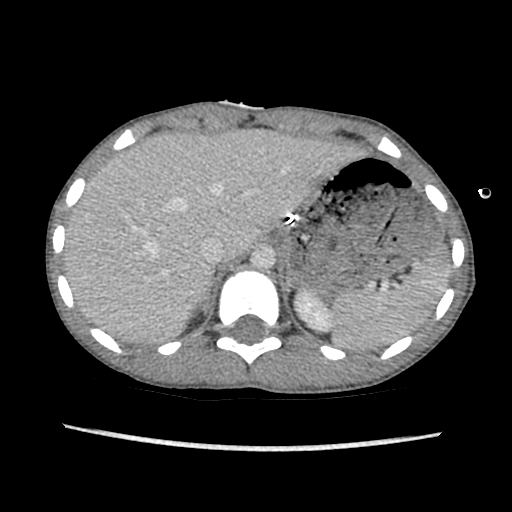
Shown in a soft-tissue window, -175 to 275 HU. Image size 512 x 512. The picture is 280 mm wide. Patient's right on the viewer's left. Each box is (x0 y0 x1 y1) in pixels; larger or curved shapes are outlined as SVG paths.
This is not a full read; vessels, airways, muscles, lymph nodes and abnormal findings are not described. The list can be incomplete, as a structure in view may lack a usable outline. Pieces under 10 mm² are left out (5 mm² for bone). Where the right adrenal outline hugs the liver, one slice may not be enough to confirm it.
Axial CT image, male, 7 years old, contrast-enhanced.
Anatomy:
| Organ or tissue | Where |
|---|---|
| Liver | outline M234 129L275 130L345 144L367 153L348 159L325 174L253 247L224 262L184 327L175 336L158 343L140 344L123 341L106 332L81 310L64 265L70 214L90 180L113 157L155 134Z |
| Right adrenal gland | (197 292 211 314) |
| Spinal canal | (235 317 263 343) |
| Stomach | outline M370 155L390 160L412 178L441 218L444 228L441 239L408 267L352 289L317 293L288 287L281 280L277 268V243L285 220L336 169L351 160Z |
| Left kidney | (294 291 333 332) |
| Spleen | outline M442 245L446 246L450 255L448 281L435 307L421 325L381 347L352 350L333 343V303L339 294H380L389 291L404 282L429 254Z |
| Bones | (53 226 64 252); (58 276 73 306); (66 178 84 206); outline M96 328L100 329L110 336L117 344L120 351L116 352L101 344L91 333V330Z; (114 129 134 149); (158 341 180 355); outline M223 337L231 338L238 344H245L248 346H251L255 343L258 344L266 338L274 337L279 340L280 345L275 349L261 353L249 363L238 353L219 347L217 345V341Z; (219 271 278 325); (321 345 344 360); (378 137 400 157); (382 336 411 359); outline M427 185L434 186L444 197L447 204V207L444 211L438 209L427 196L425 190Z; (436 289 453 318); (452 239 464 266) |
| Skin surface | outline M205 101H230L264 107L300 106L354 114L389 127L421 155L461 208L471 236L475 272L473 290L465 307L450 331L433 349L401 373L377 385L336 393L277 394L250 389L181 390L149 385L108 367L76 341L58 315L45 266L46 231L60 190L90 150L122 124L151 112Z |